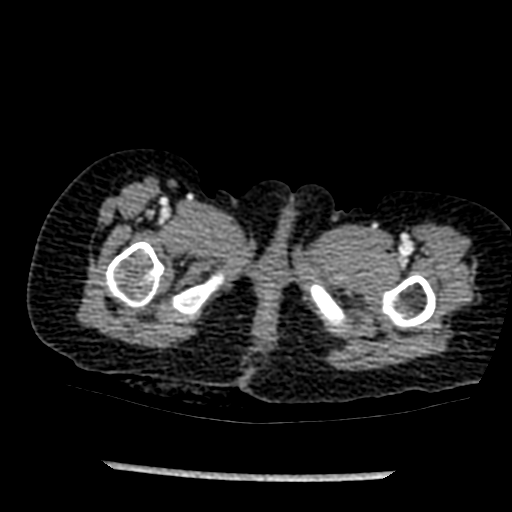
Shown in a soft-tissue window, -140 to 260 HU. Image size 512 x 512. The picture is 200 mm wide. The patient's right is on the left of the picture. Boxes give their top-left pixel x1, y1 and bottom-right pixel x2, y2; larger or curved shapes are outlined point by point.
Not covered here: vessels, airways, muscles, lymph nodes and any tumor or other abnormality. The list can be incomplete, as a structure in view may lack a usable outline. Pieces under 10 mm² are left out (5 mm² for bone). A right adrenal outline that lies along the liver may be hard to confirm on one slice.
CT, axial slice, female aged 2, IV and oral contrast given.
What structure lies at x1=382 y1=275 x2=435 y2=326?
Left proximal femur.
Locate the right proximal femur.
Outline [139, 241, 145, 241, 151, 246, 157, 259, 163, 266, 163, 271, 151, 298, 144, 305, 135, 306, 114, 291, 108, 280, 107, 272, 108, 266, 117, 256].
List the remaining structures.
Other bones: x1=108 y1=287 x2=122 y2=301; outline [214, 276, 221, 277, 222, 281, 216, 286, 214, 290, 209, 293, 194, 313, 184, 313, 174, 307, 173, 299, 175, 296, 190, 288, 205, 284]; x1=310 y1=285 x2=343 y2=323
Outer skin contour: outline [134, 148, 163, 150, 183, 158, 194, 168, 203, 191, 208, 195, 219, 190, 233, 193, 262, 182, 283, 182, 320, 188, 345, 211, 360, 208, 371, 212, 384, 197, 404, 190, 449, 194, 491, 210, 510, 223, 511, 272, 506, 304, 510, 309, 482, 371, 462, 387, 437, 393, 403, 393, 345, 403, 282, 405, 255, 399, 235, 386, 220, 389, 176, 387, 130, 373, 102, 375, 69, 361, 38, 336, 28, 313, 26, 288, 36, 240, 56, 199, 85, 168, 105, 156]